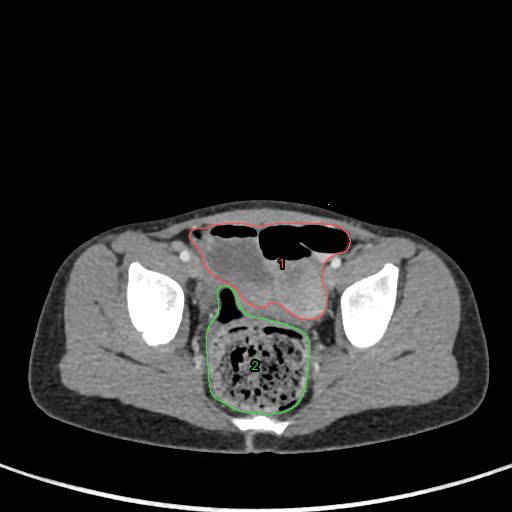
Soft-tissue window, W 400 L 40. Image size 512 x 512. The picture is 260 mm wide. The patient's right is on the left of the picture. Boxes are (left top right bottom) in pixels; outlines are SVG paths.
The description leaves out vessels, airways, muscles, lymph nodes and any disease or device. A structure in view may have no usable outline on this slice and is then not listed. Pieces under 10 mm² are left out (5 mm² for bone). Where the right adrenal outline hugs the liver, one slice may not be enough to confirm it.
Transverse CT slice, girl aged 6, with contrast.
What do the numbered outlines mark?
1: small intestine
2: rectum
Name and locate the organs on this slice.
Small intestine: outline M294 222L336 225L343 228L350 239L346 251L330 257L323 264L326 307L314 319L296 317L275 302L259 308L249 304L233 286L215 277L205 267L200 252L189 237L192 229L214 224L260 226Z
Rectum: outline M220 286H229L234 291L247 314L287 324L306 334L309 357L305 389L292 408L273 414L244 412L212 395L208 380L206 333L218 310L217 289Z
Bones: outline M135 262L148 270L167 276L182 290L181 319L173 337L165 343L156 345L147 343L130 317L128 271Z; outline M257 416H264L275 423H284L285 427L281 432L278 433L270 429H241L236 424L237 420H248Z; outline M387 264H391L397 269L395 300L389 321L383 334L376 342L366 347L356 346L349 340L344 330L342 295L351 285L377 273Z
Skin surface: outline M242 200L305 204L405 230L426 239L452 258L471 286L487 343L488 384L477 408L449 425L384 443L322 453L243 456L182 451L124 441L68 425L44 413L30 393V351L50 284L68 255L90 238L117 226Z